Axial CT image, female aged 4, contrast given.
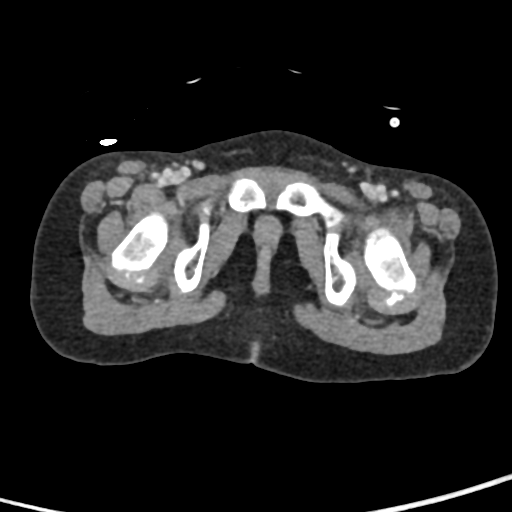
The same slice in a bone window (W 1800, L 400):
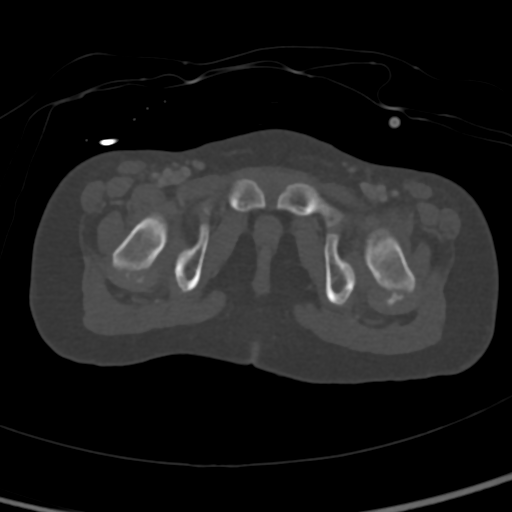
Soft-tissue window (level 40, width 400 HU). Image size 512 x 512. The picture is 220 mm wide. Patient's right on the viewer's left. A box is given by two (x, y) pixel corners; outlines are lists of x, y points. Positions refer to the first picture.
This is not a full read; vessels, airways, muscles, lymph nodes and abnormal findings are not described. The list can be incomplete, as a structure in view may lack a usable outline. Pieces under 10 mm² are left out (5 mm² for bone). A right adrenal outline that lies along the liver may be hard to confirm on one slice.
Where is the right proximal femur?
Outline (153, 212) (160, 212) (166, 218) (167, 243) (145, 272) (143, 283) (132, 283) (112, 267) (111, 254) (131, 229) (141, 219).
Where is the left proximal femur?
Outline (381, 227) (389, 228) (395, 235) (416, 278) (414, 291) (391, 307) (384, 302) (390, 296) (390, 292) (375, 281) (364, 262) (365, 238) (370, 232).
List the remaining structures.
Rectum: (258, 245)-(271, 265)
Other bones: outline (202, 224) (206, 224) (208, 227) (208, 241) (202, 262) (200, 278) (197, 285) (193, 289) (184, 292) (181, 290) (175, 279) (175, 263) (178, 255) (183, 250) (193, 247) (198, 242) (200, 226); outline (242, 179) (249, 179) (257, 184) (264, 195) (265, 205) (263, 207) (253, 207) (245, 211) (239, 211) (234, 209) (230, 205) (229, 196) (236, 182); outline (295, 183) (303, 183) (311, 186) (318, 196) (340, 215) (338, 221) (333, 226) (327, 227) (325, 220) (319, 211) (315, 211) (309, 215) (298, 215) (288, 209) (278, 208) (276, 206) (278, 197) (288, 185); outline (329, 233) (334, 233) (337, 235) (337, 254) (342, 260) (351, 266) (355, 275) (355, 284) (353, 289) (347, 299) (341, 305) (330, 302) (325, 294) (326, 269) (324, 247) (326, 244) (327, 235)
Outer skin contour: outline (264, 130) (295, 132) (367, 162) (433, 174) (452, 182) (469, 195) (489, 230) (497, 266) (493, 329) (483, 352) (470, 365) (453, 373) (415, 379) (318, 383) (242, 363) (183, 353) (121, 365) (86, 363) (71, 359) (48, 344) (36, 324) (30, 303) (32, 256) (46, 207) (70, 172) (83, 162) (112, 150) (183, 151)